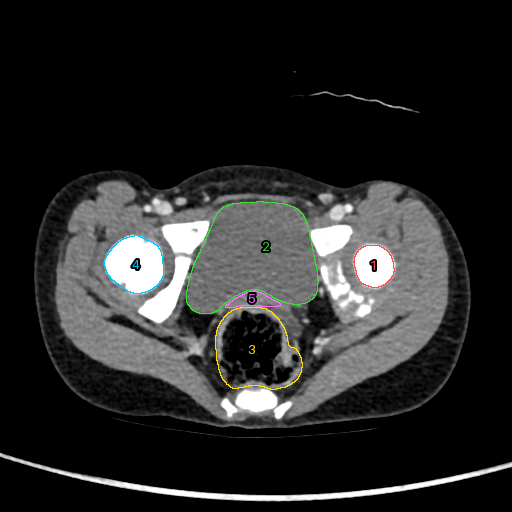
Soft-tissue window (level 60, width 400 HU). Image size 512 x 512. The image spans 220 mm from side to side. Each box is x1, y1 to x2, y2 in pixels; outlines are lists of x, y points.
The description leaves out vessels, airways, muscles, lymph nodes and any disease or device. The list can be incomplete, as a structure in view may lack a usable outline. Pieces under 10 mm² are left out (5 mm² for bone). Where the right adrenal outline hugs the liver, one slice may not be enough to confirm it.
CT, axial slice, 5 y, girl, with contrast.
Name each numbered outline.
1: upper left femur
2: bladder
3: rectum
4: upper right femur
5: uterus with cervix
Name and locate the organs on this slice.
Large bowel: x1=272 y1=307 x2=304 y2=336
Bladder: outline [256, 201, 287, 204, 303, 214, 317, 270, 316, 294, 305, 303, 292, 304, 251, 289, 236, 295, 214, 312, 192, 310, 186, 302, 187, 285, 216, 213, 228, 204]
Rectum: outline [240, 307, 266, 308, 279, 319, 288, 344, 296, 348, 301, 357, 301, 372, 294, 382, 276, 389, 258, 385, 232, 388, 222, 379, 216, 360, 216, 330, 228, 312]
Uterus with cervix: outline [254, 290, 261, 292, 279, 302, 280, 305, 242, 305, 229, 308, 225, 307, 225, 305, 234, 298, 246, 292]
Upper right femur: outline [134, 235, 156, 244, 161, 251, 163, 263, 163, 276, 159, 283, 152, 289, 141, 293, 133, 293, 121, 287, 110, 278, 104, 266, 104, 259, 111, 248, 121, 239]
Upper left femur: x1=353 y1=245 x2=394 y2=287
Remaining bones: outline [198, 221, 207, 222, 208, 227, 202, 240, 188, 255, 189, 266, 175, 305, 165, 319, 159, 322, 154, 321, 143, 315, 140, 309, 146, 301, 170, 283, 178, 255, 165, 238, 163, 228, 168, 224]; outline [262, 389, 271, 392, 279, 404, 289, 404, 289, 406, 282, 415, 277, 416, 272, 409, 251, 411, 242, 408, 238, 408, 233, 413, 229, 414, 222, 405, 222, 403, 225, 400, 234, 404, 239, 394, 243, 391, 256, 391]; x1=311 y1=226 x2=351 y2=255; outline [323, 267, 326, 267, 328, 270, 328, 282, 330, 284, 335, 284, 338, 281, 339, 275, 341, 274, 350, 289, 354, 293, 359, 295, 365, 303, 368, 303, 370, 305, 370, 309, 366, 314, 359, 315, 357, 313, 360, 305, 356, 301, 349, 301, 345, 305, 342, 305, 341, 303, 346, 298, 346, 296, 341, 295, 338, 297, 334, 297, 331, 294, 328, 284, 322, 276, 321, 269]
Body surface (skin): outline [242, 164, 284, 168, 339, 185, 372, 180, 398, 182, 423, 192, 443, 211, 459, 240, 467, 264, 470, 310, 455, 366, 443, 386, 429, 400, 407, 412, 378, 419, 296, 429, 248, 430, 115, 413, 89, 403, 65, 383, 54, 367, 42, 338, 33, 281, 36, 237, 42, 216, 54, 195, 71, 180, 99, 170, 126, 170, 156, 184, 169, 185, 211, 168]